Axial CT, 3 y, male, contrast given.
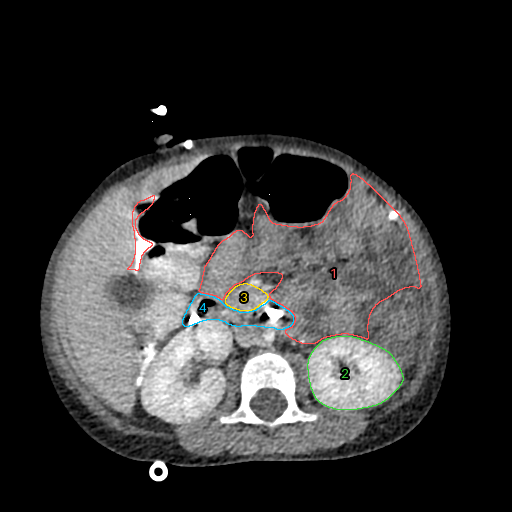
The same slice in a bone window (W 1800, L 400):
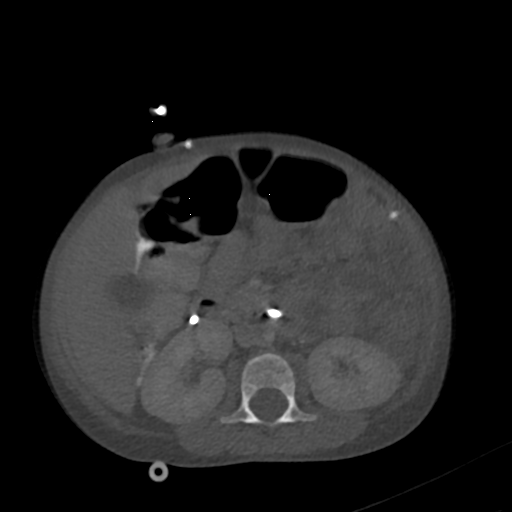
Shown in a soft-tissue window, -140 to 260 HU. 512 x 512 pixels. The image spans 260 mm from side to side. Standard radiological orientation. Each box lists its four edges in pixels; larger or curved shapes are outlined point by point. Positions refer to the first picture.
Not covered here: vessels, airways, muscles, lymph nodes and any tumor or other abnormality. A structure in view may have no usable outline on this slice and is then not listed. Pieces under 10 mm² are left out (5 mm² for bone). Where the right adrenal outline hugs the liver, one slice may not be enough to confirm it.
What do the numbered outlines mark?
1: small intestine
2: left kidney
3: pancreas
4: duodenum
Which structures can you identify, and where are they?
[{"structure": "spinal canal", "location": ["left=250, top=389, right=287, bottom=420"]},
{"structure": "liver", "location": ["outline (196, 156) (199, 158) (186, 172) (133, 205) (130, 215) (133, 235) (131, 261) (124, 269) (101, 279) (103, 296) (129, 321) (136, 338) (135, 401) (131, 411) (123, 413) (98, 395) (68, 351) (59, 317) (63, 267) (84, 226) (111, 198) (159, 170)"]},
{"structure": "gallbladder", "location": ["left=102, top=271, right=154, bottom=313"]},
{"structure": "pancreas", "location": ["left=225, top=283, right=268, bottom=310"]},
{"structure": "duodenum", "location": ["outline (197, 293) (213, 296) (227, 307) (240, 312) (255, 310) (268, 300) (271, 300) (288, 310) (293, 315) (293, 322) (290, 326) (283, 329) (255, 325) (235, 326) (218, 319) (207, 319) (189, 326) (184, 326) (182, 319)"]},
{"structure": "small intestine", "location": ["outline (152, 195) (154, 195) (152, 204) (142, 212) (135, 220) (135, 227) (138, 233) (144, 239) (151, 242) (152, 245) (141, 256) (138, 270) (127, 269) (131, 264) (135, 253) (135, 239) (132, 226) (132, 211) (137, 202)", "outline (352, 173) (369, 184) (404, 221) (421, 285) (419, 288) (400, 289) (376, 304) (369, 315) (367, 339) (342, 333) (324, 337) (315, 343) (301, 343) (289, 337) (285, 330) (292, 326) (295, 317) (269, 296) (282, 277) (277, 272) (255, 273) (230, 288) (223, 299) (198, 290) (204, 266) (217, 245) (236, 230) (242, 230) (250, 237) (253, 234) (253, 217) (258, 204) (262, 205) (273, 223) (298, 227) (317, 224) (332, 205) (346, 195)"]},
{"structure": "large intestine", "location": ["outline (245, 145) (272, 146) (335, 161) (348, 173) (347, 191) (330, 205) (319, 221) (301, 225) (273, 220) (261, 200) (244, 195) (236, 228) (214, 246) (203, 264) (199, 284) (183, 314) (180, 329) (153, 357) (137, 387) (138, 342) (128, 316) (148, 309) (155, 297) (153, 280) (140, 271) (142, 258) (154, 242) (139, 232) (137, 220) (153, 206) (159, 190) (181, 178) (201, 159)", "outline (408, 288) (417, 289) (422, 297) (424, 321) (414, 363) (405, 372) (388, 349) (370, 340) (369, 322) (372, 312) (379, 304)"]},
{"structure": "right kidney", "location": ["outline (208, 320) (226, 324) (232, 333) (231, 349) (220, 366) (225, 379) (221, 399) (208, 415) (192, 423) (175, 424) (151, 415) (140, 398) (142, 383) (151, 363) (177, 334)"]},
{"structure": "left kidney", "location": ["outline (335, 336) (356, 337) (388, 351) (403, 376) (399, 387) (381, 403) (368, 407) (335, 409) (319, 402) (310, 387) (308, 358) (322, 340)"]},
{"structure": "bones", "location": ["outline (268, 352) (280, 356) (287, 362) (293, 373) (296, 406) (305, 414) (315, 415) (315, 419) (310, 421) (298, 419) (293, 422) (270, 425) (285, 411) (288, 401) (278, 388) (264, 386) (255, 392) (248, 404) (262, 423) (246, 423) (239, 420) (223, 423) (220, 419) (231, 416) (241, 405) (242, 373) (246, 364) (252, 358)"]},
{"structure": "skin surface", "location": ["outline (253, 134) (296, 136) (350, 156) (385, 179) (417, 212) (435, 242) (449, 290) (451, 339) (445, 375) (435, 401) (420, 422) (401, 438) (379, 449) (339, 459) (248, 461) (177, 467) (157, 472) (91, 438) (68, 415) (54, 393) (40, 344) (39, 308) (44, 273) (58, 238) (95, 187) (112, 171) (144, 153) (160, 138)"]}]